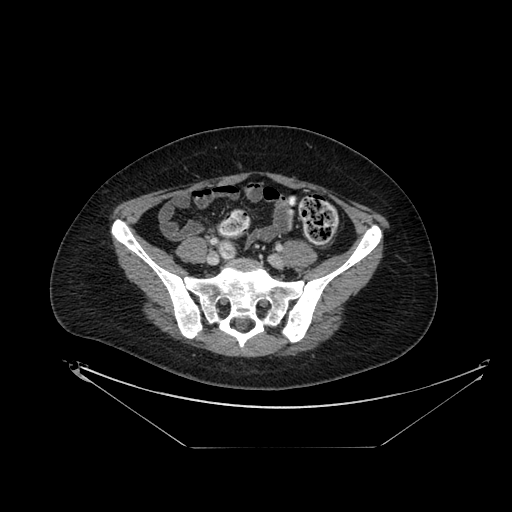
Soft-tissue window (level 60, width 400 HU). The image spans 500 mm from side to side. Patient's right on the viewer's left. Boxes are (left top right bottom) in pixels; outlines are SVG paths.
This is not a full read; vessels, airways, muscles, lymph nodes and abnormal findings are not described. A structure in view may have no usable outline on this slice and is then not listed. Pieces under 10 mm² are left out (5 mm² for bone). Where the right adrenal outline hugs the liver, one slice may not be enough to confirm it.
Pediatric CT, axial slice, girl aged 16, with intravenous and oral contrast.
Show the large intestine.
At (216 209 250 259); (298 193 338 246).
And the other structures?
Small intestine: outline M222 184L235 185L239 189L238 196L233 199L229 197L214 199L205 208H200L191 197L188 207L176 206L169 218L171 222L178 225L175 230L176 232L182 229L190 219L199 222L203 226V232L189 235L177 241L162 236L158 226L157 215L160 208L167 201L202 186Z; outline M251 181L266 182L274 186L284 195L297 193L298 200L295 206L293 230L290 233H286L271 241H265L258 238L255 239L243 250L242 244L249 232L254 228L268 226L272 221L273 203L270 200L266 201L261 198L257 202H254L242 192L241 185Z
Bones: outline M116 220L126 225L157 265L182 280L185 277L213 278L228 267L241 272L260 268L275 280L302 281L305 285L342 266L373 226L379 228L381 236L369 253L325 285L301 339L293 342L283 332L299 298L287 301L285 312L275 325L264 321L272 311V305L268 299L261 298L254 307L263 331L248 338L241 346L234 336L220 329L218 320H208L200 297L190 289L187 292L199 311L201 329L191 338L181 332L168 289L154 269L112 233Z with a hole M218 299L230 302V313L221 321L215 307Z with a hole M245 315L255 322L248 330L240 332L230 327L232 317Z
Skin surface: outline M260 124L293 126L332 138L377 165L406 194L427 233L437 275V304L424 335L400 357L361 373L309 387L254 391L192 381L104 343L67 331L52 310L50 274L66 231L88 199L118 171L174 140L216 128Z